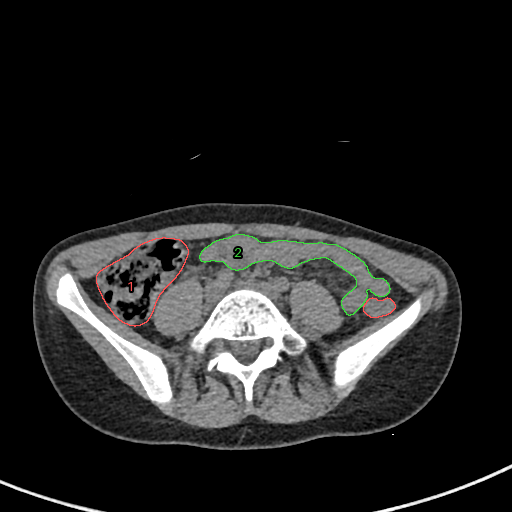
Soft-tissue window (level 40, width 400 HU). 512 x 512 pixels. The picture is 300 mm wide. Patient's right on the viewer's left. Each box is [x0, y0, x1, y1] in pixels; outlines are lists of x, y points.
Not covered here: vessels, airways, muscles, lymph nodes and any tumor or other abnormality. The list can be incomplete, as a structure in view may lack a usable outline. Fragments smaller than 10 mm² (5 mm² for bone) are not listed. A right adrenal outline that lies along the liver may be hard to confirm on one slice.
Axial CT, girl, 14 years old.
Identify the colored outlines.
1: large bowel
2: small bowel
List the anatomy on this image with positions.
Small bowel: outline 235,234 252,236 261,242 287,240 336,244 363,261 373,277 386,280 389,292 378,296 368,289 363,304 353,314 348,315 342,308 341,300 356,285 356,280 325,257 310,259 292,268 271,260 263,260 238,270 231,269 222,261 200,260 199,255 205,247; area 16.6 cm²
Large bowel: outline 162,237 179,239 186,245 188,254 185,262 176,277 159,295 148,320 135,326 124,323 113,314 102,298 96,275 140,244; [363, 297, 395, 317]; area 19.1 cm²
Bone: outline 66,274 71,276 88,309 104,325 120,337 152,353 161,360 171,392 168,401 159,402 151,399 133,368 105,336 80,315 58,303 56,291 59,280; outline 240,290 258,292 265,296 304,341 304,345 291,353 281,349 278,351 275,363 261,370 253,381 250,400 246,398 243,382 236,375 219,370 216,363 210,369 208,366 211,360 225,352 240,364 248,366 274,344 272,337 268,335 243,340 213,337 201,349 192,345 216,306 226,296; outline 416,301 419,301 419,311 409,326 389,341 357,376 343,385 337,384 335,381 335,372 338,356 344,350 387,325
Body surface (skin): outline 211,202 304,208 419,244 440,256 450,267 459,287 461,326 453,361 433,397 413,416 383,431 325,437 267,449 133,443 106,435 78,418 51,384 36,344 32,301 36,274 42,260 56,244 74,234 161,210